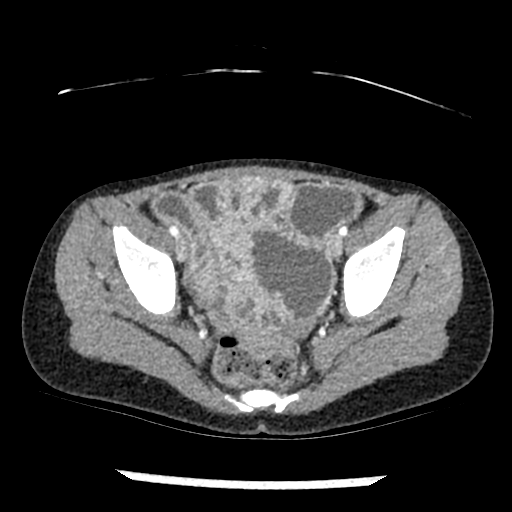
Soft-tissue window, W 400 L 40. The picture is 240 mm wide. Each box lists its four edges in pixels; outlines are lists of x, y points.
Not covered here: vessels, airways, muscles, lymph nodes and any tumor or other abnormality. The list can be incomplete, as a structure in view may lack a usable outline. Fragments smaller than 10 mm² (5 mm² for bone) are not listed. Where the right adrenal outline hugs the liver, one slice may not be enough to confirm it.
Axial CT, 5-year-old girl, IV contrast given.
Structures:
The small intestine is at outline (246, 175) (300, 183) (343, 184) (357, 190) (363, 198) (361, 210) (329, 235) (327, 243) (335, 271) (334, 287) (325, 308) (311, 319) (289, 323) (276, 330) (246, 328) (236, 325) (220, 307) (203, 304) (192, 285) (188, 239) (179, 229) (158, 219) (151, 209) (152, 199) (160, 192) (184, 193) (194, 184). The large intestine is at left=256, top=334, right=292, bottom=349. Rectum at outline (222, 334) (236, 336) (251, 348) (262, 352) (278, 348) (292, 351) (297, 359) (297, 372) (293, 383) (287, 388) (278, 389) (264, 385) (235, 387) (219, 382) (212, 374) (212, 360) (216, 343). Uterus and cervix at left=240, top=330, right=270, bottom=345. Gonads (ovaries) at left=210, top=311, right=231, bottom=330; left=285, top=322, right=313, bottom=338. Bones at outline (114, 226) (124, 226) (140, 241) (166, 254) (171, 260) (175, 275) (175, 299) (169, 311) (157, 314) (148, 310) (130, 289) (115, 252); outline (253, 390) (266, 390) (273, 392) (280, 398) (297, 394) (298, 398) (289, 402) (281, 411) (277, 412) (275, 410) (276, 405) (274, 403) (271, 403) (266, 406) (254, 407) (250, 411) (243, 411) (232, 401) (228, 400) (225, 397) (228, 396) (237, 402) (244, 403) (245, 402) (242, 399) (242, 395); outline (395, 226) (401, 228) (405, 233) (398, 266) (389, 289) (373, 310) (362, 316) (353, 316) (348, 311) (344, 299) (343, 278) (346, 262) (356, 252) (382, 237). Skin surface at outline (234, 158) (279, 158) (327, 164) (413, 184) (446, 205) (470, 235) (491, 291) (491, 344) (482, 367) (473, 379) (449, 396) (427, 405) (358, 425) (293, 436) (219, 433) (71, 395) (45, 382) (33, 368) (24, 348) (22, 312) (36, 258) (62, 212) (78, 197) (104, 184) (196, 163).